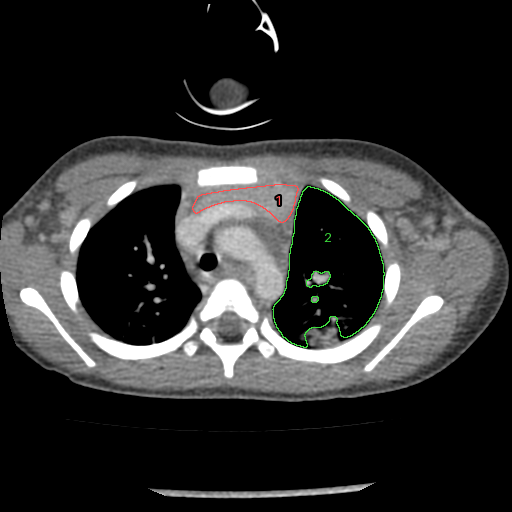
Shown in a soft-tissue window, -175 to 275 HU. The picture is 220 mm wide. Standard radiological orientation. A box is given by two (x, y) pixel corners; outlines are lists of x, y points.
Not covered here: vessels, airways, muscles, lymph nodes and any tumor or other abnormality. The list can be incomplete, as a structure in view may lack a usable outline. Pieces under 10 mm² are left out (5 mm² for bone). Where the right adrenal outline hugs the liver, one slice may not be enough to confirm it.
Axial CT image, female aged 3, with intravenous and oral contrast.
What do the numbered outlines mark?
1: thymus
2: left lung
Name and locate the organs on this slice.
- Right lung: outline (165, 185) (179, 188) (179, 202) (173, 217) (175, 247) (185, 272) (201, 296) (185, 324) (173, 335) (146, 344) (128, 343) (106, 332) (84, 307) (76, 277) (78, 257) (90, 230) (119, 203) (142, 190)
- Thymus: outline (274, 184) (295, 185) (298, 188) (293, 209) (288, 218) (283, 222) (278, 221) (261, 206) (245, 200) (225, 201) (207, 207) (197, 213) (192, 209) (197, 196) (201, 194)
- Spinal canal: (214, 311)-(244, 338)
- Left lung: outline (307, 186) (338, 199) (368, 227) (377, 243) (384, 275) (377, 307) (363, 327) (343, 337) (337, 319) (331, 316) (325, 325) (312, 327) (305, 333) (307, 346) (303, 347) (282, 336) (274, 322) (272, 309) (286, 287) (296, 208) with a hole (314, 271) (327, 271) (330, 275) (327, 282) (308, 286) (306, 281)
- Skeleton: outline (28, 287) (33, 288) (41, 296) (67, 334) (79, 346) (82, 351) (94, 362) (93, 366) (89, 366) (85, 362) (58, 331) (53, 322) (42, 311) (26, 304) (21, 299) (20, 292) (24, 288); (60, 271)-(77, 310); (69, 219)-(90, 251); outline (193, 319) (196, 324) (196, 328) (189, 337) (175, 349) (150, 358) (120, 358) (101, 348) (92, 339) (91, 336) (91, 334) (97, 334) (131, 346) (148, 346) (164, 342) (176, 336) (182, 332); (108, 182)-(135, 205); (184, 342)-(196, 355); (198, 166)-(257, 185); outline (228, 279) (236, 280) (244, 287) (251, 304) (257, 312) (258, 318) (255, 322) (240, 316) (232, 309) (226, 309) (218, 316) (205, 321) (201, 319) (200, 313) (216, 285) (219, 282); outline (265, 318) (269, 326) (286, 342) (308, 350) (334, 348) (353, 339) (372, 326) (378, 325) (380, 327) (376, 336) (360, 352) (335, 363) (293, 359) (282, 355) (275, 347) (272, 353) (265, 357) (260, 351) (258, 343) (253, 342) (238, 356) (233, 364) (232, 375) (227, 377) (224, 374) (222, 360) (201, 339) (201, 332) (204, 328) (208, 328) (218, 344) (238, 345) (243, 342) (246, 332) (253, 327) (258, 340) (269, 344) (270, 342) (260, 328); (322, 179)-(349, 200); outline (431, 295) (439, 296) (443, 300) (443, 303) (440, 308) (437, 311) (422, 317) (413, 324) (397, 343) (369, 371) (366, 371) (364, 368) (396, 336) (413, 315) (422, 301); (367, 212)-(387, 244); (385, 263)-(400, 302)
- Outer skin contour: outline (118, 135) (202, 141) (339, 138) (390, 148) (427, 171) (494, 232) (510, 255) (510, 292) (483, 332) (453, 362) (421, 382) (394, 391) (351, 398) (284, 402) (142, 397) (76, 383) (34, 361) (15, 339) (1, 305) (4, 301) (0, 281) (1, 216) (65, 153) (90, 140); (212, 84)-(242, 114)